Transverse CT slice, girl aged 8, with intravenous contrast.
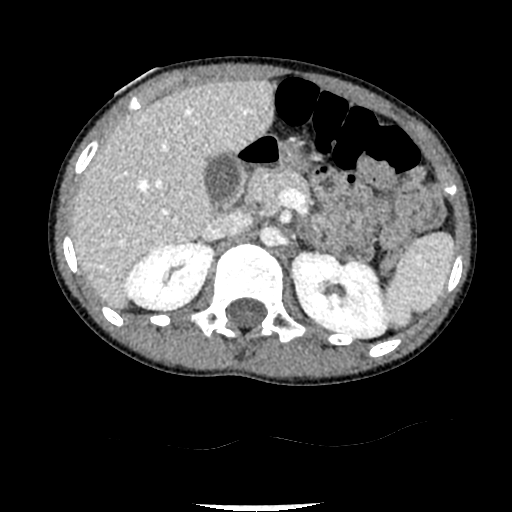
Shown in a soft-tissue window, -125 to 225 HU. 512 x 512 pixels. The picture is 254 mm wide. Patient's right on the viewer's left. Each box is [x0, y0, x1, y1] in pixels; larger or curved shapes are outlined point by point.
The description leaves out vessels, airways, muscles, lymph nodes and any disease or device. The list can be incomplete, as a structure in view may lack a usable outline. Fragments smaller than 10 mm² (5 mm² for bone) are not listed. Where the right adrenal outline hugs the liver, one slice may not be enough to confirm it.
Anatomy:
Liver at outline 254,79 269,80 273,85 271,123 266,130 236,149 216,149 203,159 200,166 201,189 213,214 199,238 167,242 143,252 129,266 121,283 128,305 122,309 108,305 92,290 81,271 72,231 76,192 98,148 122,120 172,92 202,83. Right kidney at outline 184,242 208,244 214,250 207,275 197,295 185,305 165,311 146,309 131,300 124,292 123,285 133,265 153,248. The gallbladder is at outline 215,152 232,153 237,159 242,171 241,189 236,200 230,205 218,208 211,207 208,204 202,180 204,164 208,157. The spinal canal is at outline 241,297 256,298 261,300 265,304 267,308 267,313 264,318 256,325 247,328 240,327 234,324 228,317 228,304 232,300. Duodenum: outline 264,133 271,133 278,139 282,160 287,169 267,171 260,174 251,186 247,207 244,209 231,210 230,207 239,199 242,193 244,182 244,171 235,153 244,145. Pancreas: outline 282,171 294,172 301,175 307,181 309,186 309,200 307,200 306,196 300,190 294,187 285,187 277,195 280,208 274,215 263,216 255,213 250,207 250,194 256,181 265,174. The large intestine is at outline 287,75 307,78 399,124 418,144 421,162 402,174 392,189 379,191 357,171 338,169 326,157 316,158 311,152 310,125 306,123 292,128 274,116 275,85; outline 410,237 414,237 415,239 403,251 397,260 391,274 388,277 381,278 378,274 378,266 383,256 387,252 399,248. Stomach at outline 283,139 292,142 302,151 311,166 307,171 297,171 289,167 284,162 283,153 280,145 280,140. The left kidney is at outline 306,251 329,254 341,265 363,262 374,271 388,322 384,332 370,338 339,333 322,327 304,311 296,295 291,263 298,253. The small intestine is at outline 324,162 338,171 357,173 371,189 380,193 393,190 402,176 424,164 428,174 423,183 435,181 439,184 447,207 447,218 433,230 409,235 395,248 382,249 376,242 375,254 369,261 342,260 328,251 315,248 298,237 296,225 302,215 311,213 316,207 317,200 308,173 317,163. Spleen: outline 437,231 446,232 453,239 453,253 444,286 426,311 418,313 412,310 412,321 405,326 394,328 390,324 385,307 385,290 402,255 411,244. The bones are at [63, 237, 77, 271]; [76, 142, 97, 173]; [102, 307, 122, 326]; [130, 98, 140, 109]; [150, 315, 169, 326]; outline 242,244 265,250 277,262 282,275 281,302 288,316 304,328 301,335 281,341 276,331 262,333 261,324 267,315 267,308 261,300 253,297 233,299 225,307 227,321 224,326 233,332 232,336 215,329 207,335 192,318 212,303 216,268 220,258 231,248; [329, 333, 352, 344]; [370, 339, 399, 356]; [448, 257, 461, 290]. Skin surface at outline 219,56 283,58 336,70 369,82 424,117 451,149 465,174 473,199 477,233 475,264 465,297 449,323 410,360 377,375 325,385 283,385 231,375 180,375 148,366 117,350 98,336 67,300 50,260 48,215 56,177 76,136 118,90 145,72 177,62.